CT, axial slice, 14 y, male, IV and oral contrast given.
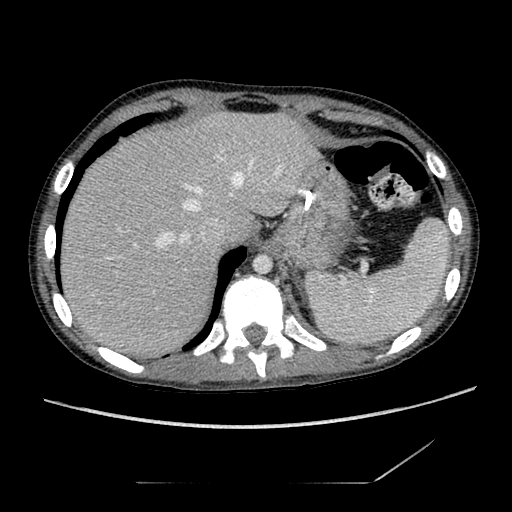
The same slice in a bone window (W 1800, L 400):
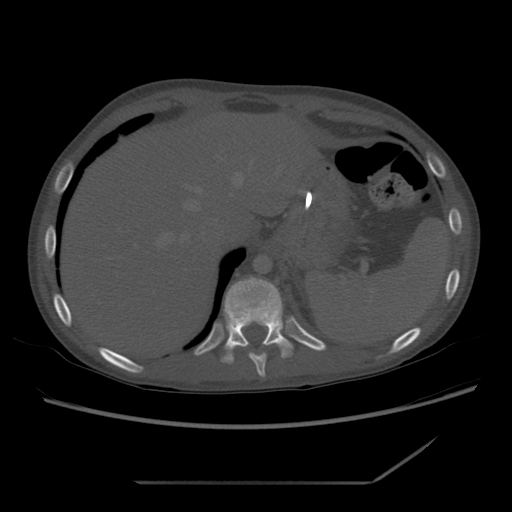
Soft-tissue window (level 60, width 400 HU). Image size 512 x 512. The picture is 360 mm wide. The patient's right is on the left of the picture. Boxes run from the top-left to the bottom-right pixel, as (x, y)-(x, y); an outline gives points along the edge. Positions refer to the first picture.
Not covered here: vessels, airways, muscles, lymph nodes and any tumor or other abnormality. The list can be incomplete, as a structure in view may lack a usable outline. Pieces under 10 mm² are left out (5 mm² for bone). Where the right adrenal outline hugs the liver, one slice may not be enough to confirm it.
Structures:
[{"structure": "right lung", "location": ["outline (144, 114) (150, 114) (152, 119) (126, 135) (119, 133) (117, 135) (116, 141) (97, 155) (83, 169) (83, 172) (67, 202) (67, 208) (63, 216) (60, 236) (58, 239) (56, 221) (58, 217) (58, 209) (60, 207) (60, 201) (80, 161) (103, 136) (115, 130) (121, 124)", "outline (239, 248) (244, 249) (245, 255) (243, 260) (233, 269) (231, 276) (223, 290) (216, 317) (211, 322) (211, 326) (208, 333) (199, 342) (191, 344) (191, 342) (204, 329) (210, 319) (212, 309) (214, 307) (216, 287) (218, 285) (220, 263) (229, 252)"], "area": "about 12.1 cm² on this slice"},
{"structure": "liver", "location": ["outline (217, 111) (288, 114) (303, 127) (322, 158) (305, 170) (292, 199) (282, 211) (274, 216) (252, 213) (259, 222) (258, 231) (218, 258) (203, 320) (181, 344) (146, 358) (116, 351) (81, 329) (64, 295) (61, 246) (64, 221) (72, 198) (85, 171) (118, 144) (142, 132) (194, 122)"], "area": "about 199.1 cm² on this slice"},
{"structure": "spinal canal", "location": ["(245, 325)-(264, 343)"]},
{"structure": "stomach", "location": ["outline (323, 160) (336, 168) (350, 188) (349, 236) (343, 253) (333, 265) (326, 268) (300, 267) (283, 259) (266, 243) (288, 212) (309, 169)"], "area": "about 30.2 cm² on this slice"},
{"structure": "spleen", "location": ["outline (427, 217) (438, 218) (446, 227) (449, 253) (441, 288) (426, 313) (399, 333) (371, 343) (347, 343) (325, 335) (310, 309) (305, 273) (321, 270) (330, 274) (348, 272) (370, 276) (399, 266) (405, 259) (407, 244)"], "area": "about 49.8 cm² on this slice"},
{"structure": "large intestine", "location": ["outline (382, 140) (403, 144) (419, 159) (431, 180) (431, 203) (408, 209) (378, 210) (370, 202) (367, 189) (349, 182) (332, 160) (335, 152) (344, 146) (372, 144)"], "area": "about 24.7 cm² on this slice"},
{"structure": "skeleton", "location": ["(44, 226)-(55, 258)", "outline (54, 294) (59, 294) (64, 299) (71, 313) (72, 319) (70, 325) (68, 326) (61, 320) (55, 310) (53, 303)", "outline (68, 163) (71, 163) (73, 167) (71, 177) (66, 187) (60, 193) (58, 193) (54, 188) (54, 184) (60, 170)", "outline (101, 347) (105, 347) (125, 356) (139, 366) (142, 366) (143, 369) (139, 372) (134, 373) (115, 366) (101, 356) (98, 351) (98, 349)", "outline (215, 323) (221, 324) (223, 329) (223, 338) (216, 346) (208, 351) (196, 355) (194, 351) (208, 337)", "outline (251, 276) (266, 280) (273, 284) (279, 292) (283, 323) (280, 332) (291, 343) (292, 353) (283, 358) (276, 344) (264, 345) (262, 342) (267, 328) (253, 321) (242, 328) (248, 344) (244, 347) (236, 346) (231, 351) (233, 361) (224, 362) (221, 361) (221, 358) (226, 354) (224, 346) (228, 338) (224, 300) (233, 284)", "(248, 352)-(266, 376)", "outline (290, 316) (292, 316) (308, 333) (321, 340) (325, 344) (325, 349) (320, 351) (314, 350) (290, 336) (286, 331) (286, 320)", "outline (414, 327) (420, 328) (421, 330) (419, 335) (410, 344) (400, 350) (388, 353) (391, 349) (394, 340) (404, 332)", "(427, 153)-(445, 177)", "(445, 268)-(459, 299)", "(448, 208)-(462, 234)"]},
{"structure": "outer skin contour", "location": ["outline (178, 79) (345, 90) (391, 106) (426, 133) (463, 178) (473, 199) (479, 224) (479, 249) (473, 281) (450, 327) (417, 355) (376, 375) (327, 385) (248, 393) (191, 393) (125, 383) (94, 370) (72, 355) (46, 323) (30, 283) (28, 240) (38, 198) (60, 155) (105, 106) (134, 88)"]}]